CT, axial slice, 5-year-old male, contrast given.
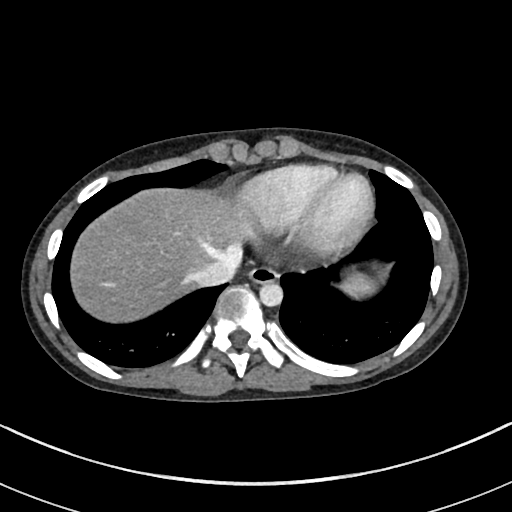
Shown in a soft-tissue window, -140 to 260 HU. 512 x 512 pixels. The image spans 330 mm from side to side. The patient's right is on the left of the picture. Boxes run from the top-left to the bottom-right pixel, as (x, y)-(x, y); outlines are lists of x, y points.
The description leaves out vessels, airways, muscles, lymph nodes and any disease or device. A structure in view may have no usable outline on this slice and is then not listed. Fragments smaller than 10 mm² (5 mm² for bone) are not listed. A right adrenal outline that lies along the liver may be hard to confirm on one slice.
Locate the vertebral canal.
At (230, 330)-(248, 346).
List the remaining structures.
- Right lung: outline (197, 160) (220, 164) (223, 169) (184, 187) (140, 189) (90, 221) (73, 245) (68, 269) (71, 293) (86, 314) (105, 324) (138, 322) (197, 290) (218, 286) (222, 289) (195, 336) (171, 357) (142, 367) (107, 363) (87, 352) (73, 339) (58, 312) (52, 293) (52, 274) (64, 231) (81, 205) (106, 186) (130, 176) (163, 172); area 44.8 cm²
- Left lung: outline (373, 170) (402, 186) (421, 213) (433, 257) (429, 289) (418, 319) (396, 343) (359, 361) (336, 363) (308, 353) (284, 330) (280, 322) (284, 299) (281, 278) (286, 274) (304, 276) (315, 270) (329, 272) (332, 269) (327, 287) (352, 304) (363, 305) (383, 294) (392, 278) (396, 260) (378, 254) (356, 254) (378, 223) (376, 188) (370, 177); area 58.4 cm²
- Heart: outline (302, 161) (338, 164) (360, 173) (373, 188) (374, 207) (369, 225) (354, 247) (326, 263) (298, 268) (274, 263) (259, 254) (244, 237) (235, 206) (240, 189) (252, 176) (271, 166); area 49.3 cm²
- Esophagus: (249, 267)-(277, 283); area 1.6 cm²
- Liver: outline (154, 189) (232, 195) (233, 214) (243, 239) (225, 247) (202, 242) (206, 253) (217, 259) (209, 265) (189, 270) (181, 282) (193, 281) (197, 286) (152, 313) (119, 322) (97, 317) (81, 305) (73, 288) (71, 266) (76, 245) (86, 228) (100, 216) (128, 198); area 64.7 cm²
- Spleen: (339, 272)-(379, 298); area 3.3 cm²
- Bone: outline (47, 293) (51, 295) (56, 307) (58, 327) (54, 325) (50, 319) (44, 305) (44, 295); (47, 230)-(61, 258); outline (103, 177) (107, 179) (105, 184) (92, 195) (83, 201) (79, 202) (77, 199) (80, 192) (92, 182); outline (78, 353) (87, 354) (99, 360) (120, 377) (110, 378) (94, 371) (80, 360) (78, 357); outline (201, 331) (203, 331) (206, 337) (198, 352) (191, 359) (174, 365) (180, 356) (189, 348); outline (241, 289) (250, 293) (258, 303) (263, 323) (265, 325) (274, 323) (283, 335) (303, 353) (325, 363) (355, 369) (356, 372) (348, 376) (327, 376) (309, 370) (296, 363) (281, 350) (269, 335) (267, 328) (261, 336) (282, 358) (278, 367) (268, 361) (259, 347) (254, 349) (248, 345) (250, 334) (240, 325) (237, 325) (228, 333) (227, 338) (231, 344) (225, 351) (213, 345) (214, 328) (220, 318) (234, 322) (236, 318) (243, 315) (245, 309) (242, 299) (245, 294); outline (230, 353) (235, 353) (238, 355) (247, 353) (249, 355) (243, 375) (241, 377) (238, 375) (236, 367) (228, 355); outline (386, 167) (393, 168) (402, 173) (410, 180) (412, 186) (406, 187) (392, 179) (386, 173); outline (421, 322) (423, 322) (424, 327) (418, 337) (401, 353) (394, 355) (395, 351) (405, 336) (417, 324); (424, 212)-(441, 239); (430, 266)-(441, 294)
- Body surface (skin): outline (250, 128) (303, 128) (352, 136) (393, 154) (433, 188) (459, 229) (468, 265) (465, 301) (448, 336) (424, 361) (401, 375) (364, 389) (317, 397) (214, 403) (170, 401) (104, 391) (69, 374) (36, 339) (22, 304) (24, 256) (40, 223) (79, 180) (119, 154) (179, 136)